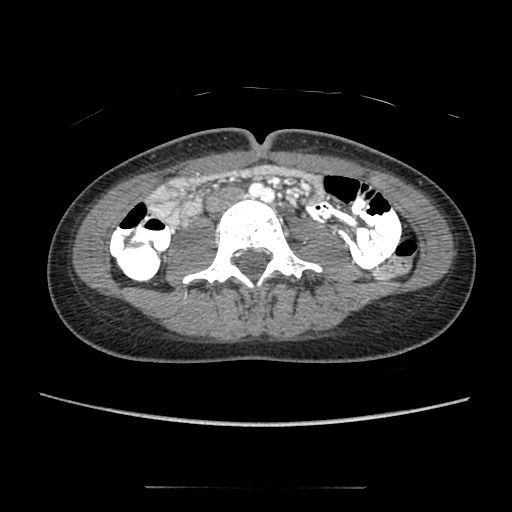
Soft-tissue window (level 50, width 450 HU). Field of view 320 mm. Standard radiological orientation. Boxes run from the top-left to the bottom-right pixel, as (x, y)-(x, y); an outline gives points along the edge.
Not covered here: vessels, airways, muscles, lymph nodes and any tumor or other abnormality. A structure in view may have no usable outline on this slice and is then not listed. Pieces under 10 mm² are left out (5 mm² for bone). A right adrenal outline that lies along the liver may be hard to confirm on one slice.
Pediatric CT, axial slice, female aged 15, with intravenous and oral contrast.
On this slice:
- Large intestine: outline (140, 200) (144, 200) (149, 211) (166, 223) (171, 231) (170, 243) (161, 254) (159, 268) (146, 281) (126, 276) (108, 249) (113, 228) (122, 215); outline (405, 237) (415, 238) (418, 244) (418, 251) (409, 274) (384, 279) (375, 279) (371, 274) (372, 271) (384, 262) (395, 251) (401, 240)
- Small intestine: outline (265, 163) (312, 173) (349, 176) (370, 183) (389, 200) (398, 217) (401, 230) (395, 248) (368, 268) (359, 265) (339, 232) (341, 228) (350, 233) (352, 229) (339, 219) (322, 222) (315, 218) (305, 206) (313, 193) (313, 186) (288, 175) (236, 175) (203, 183) (195, 188) (202, 201) (201, 211) (178, 227) (173, 227) (149, 206) (147, 197) (168, 178)
- Skeleton: outline (242, 200) (261, 202) (270, 207) (279, 220) (285, 241) (294, 255) (303, 261) (316, 264) (320, 270) (307, 268) (299, 276) (286, 275) (274, 270) (263, 278) (273, 254) (267, 248) (250, 246) (236, 250) (230, 262) (250, 281) (251, 286) (235, 276) (223, 281) (196, 278) (184, 282) (185, 277) (211, 265) (218, 250) (220, 220) (230, 207)
- Outer skin contour: outline (214, 128) (239, 128) (259, 137) (288, 128) (325, 132) (387, 154) (430, 179) (459, 209) (473, 239) (473, 284) (455, 319) (438, 336) (415, 349) (382, 359) (346, 363) (264, 359) (152, 363) (115, 357) (82, 341) (58, 315) (47, 282) (50, 244) (62, 216) (91, 183) (114, 166) (164, 142)